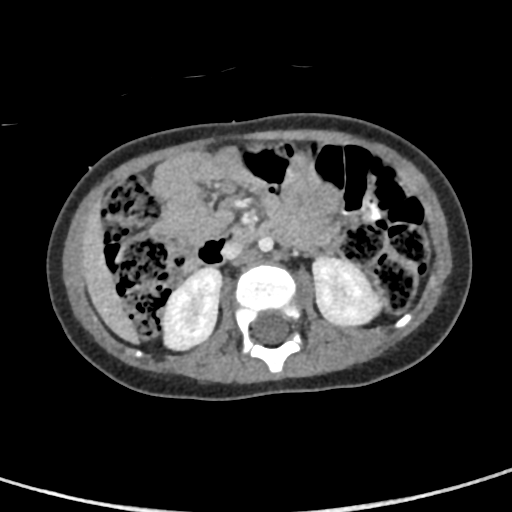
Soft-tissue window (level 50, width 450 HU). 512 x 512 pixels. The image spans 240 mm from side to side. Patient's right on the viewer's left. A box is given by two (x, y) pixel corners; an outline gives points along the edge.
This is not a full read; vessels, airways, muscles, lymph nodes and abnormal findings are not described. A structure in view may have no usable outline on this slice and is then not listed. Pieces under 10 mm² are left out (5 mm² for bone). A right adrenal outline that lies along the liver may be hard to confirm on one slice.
Axial CT, 2-year-old boy, with contrast.
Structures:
| Structure | Location |
|---|---|
| Liver | outline (94, 207) (97, 208) (100, 252) (103, 264) (121, 311) (135, 337) (134, 342) (119, 335) (106, 323) (96, 308) (87, 286) (83, 267) (83, 236) (88, 216) |
| Large bowel | outline (131, 171) (143, 179) (162, 207) (160, 217) (148, 230) (149, 236) (177, 253) (187, 255) (184, 279) (170, 295) (163, 310) (161, 334) (147, 342) (139, 340) (122, 310) (106, 269) (101, 244) (102, 199); outline (287, 139) (362, 144) (388, 161) (422, 201) (432, 258) (410, 308) (402, 316) (389, 315) (368, 276) (334, 253) (332, 244) (342, 226) (338, 214) (342, 203) (340, 193) (318, 176) (307, 153) (299, 151) (287, 157) (279, 150) (279, 143) |
| Small bowel | outline (250, 144) (272, 144) (288, 159) (299, 153) (306, 154) (316, 176) (337, 191) (340, 225) (331, 241) (333, 255) (314, 259) (283, 245) (275, 237) (273, 224) (263, 214) (262, 201) (256, 191) (233, 181) (216, 180) (204, 185) (207, 204) (215, 208) (223, 200) (232, 200) (235, 218) (223, 232) (207, 236) (197, 243) (194, 255) (198, 266) (186, 277) (189, 254) (177, 251) (162, 239) (150, 235) (151, 228) (164, 214) (162, 203) (151, 185) (154, 170) (159, 163) (177, 154) (221, 145) |
| Right kidney | outline (203, 268) (216, 268) (222, 276) (215, 327) (210, 336) (201, 344) (187, 350) (171, 350) (165, 346) (163, 339) (166, 306) (175, 291) (193, 273) |
| Duodenum | outline (226, 232) (231, 232) (234, 235) (234, 239) (229, 242) (223, 249) (223, 264) (220, 266) (201, 264) (196, 256) (196, 249) (199, 244) (203, 240) (219, 236); (257, 221)-(272, 237) |
| Vertebral canal | outline (267, 312) (276, 312) (282, 315) (288, 323) (288, 333) (286, 337) (277, 343) (262, 342) (255, 336) (253, 331) (254, 322) (258, 317) |
| Left kidney | outline (325, 257) (339, 259) (365, 275) (382, 304) (378, 314) (370, 321) (362, 325) (346, 326) (332, 323) (324, 317) (316, 301) (313, 264) |
| Bone | outline (260, 265) (275, 266) (285, 270) (295, 285) (287, 305) (297, 311) (296, 317) (288, 315) (282, 307) (269, 307) (260, 309) (247, 325) (249, 340) (254, 345) (257, 344) (264, 348) (278, 348) (292, 340) (294, 336) (299, 337) (299, 349) (287, 356) (281, 370) (277, 372) (271, 371) (261, 358) (252, 356) (249, 351) (244, 351) (244, 334) (236, 318) (237, 311) (242, 307) (236, 297) (237, 287) (247, 271); (396, 315)-(410, 326) |
| Body surface (skin) | outline (292, 112) (339, 114) (390, 130) (425, 154) (451, 185) (469, 232) (471, 279) (463, 306) (443, 340) (414, 365) (366, 385) (305, 393) (282, 392) (229, 401) (149, 395) (131, 389) (97, 369) (64, 332) (52, 305) (46, 277) (46, 256) (52, 229) (78, 181) (103, 156) (148, 134) (192, 124) (232, 122) |